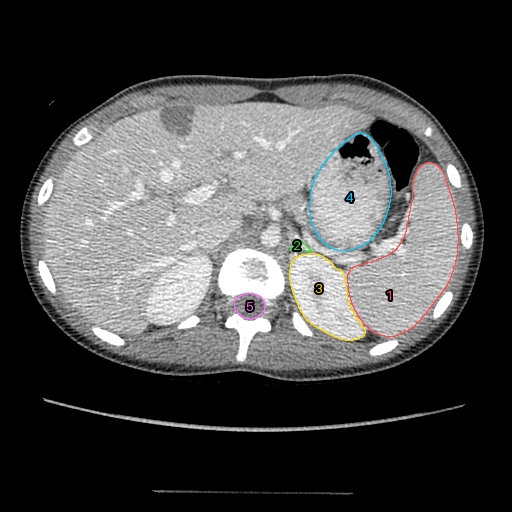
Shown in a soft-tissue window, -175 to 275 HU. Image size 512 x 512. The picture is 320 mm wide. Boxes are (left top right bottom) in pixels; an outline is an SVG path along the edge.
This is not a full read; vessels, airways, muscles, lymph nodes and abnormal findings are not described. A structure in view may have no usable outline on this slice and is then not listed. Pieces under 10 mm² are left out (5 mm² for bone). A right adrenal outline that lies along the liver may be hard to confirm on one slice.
CT, axial slice, 16-year-old female, IV and oral contrast given.
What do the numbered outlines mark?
1: spleen
2: left adrenal gland
3: left kidney
4: stomach
5: spinal canal
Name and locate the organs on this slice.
The liver is at outline M256 102L306 109L341 106L365 112L374 119L337 144L300 187L242 217L163 270L151 283L145 297L147 326L144 329L125 333L84 317L56 282L44 241L48 205L73 157L112 125L143 111L178 104L211 106Z; 156.6 cm². Right kidney: outline M195 254H205L212 262L210 281L200 305L189 315L168 325H154L148 322L146 304L154 283L178 261Z; 12.9 cm². Right adrenal gland at (200 248 218 259). Spinal canal at outline M246 293H252L260 296L265 303V307L262 313L252 319L241 316L234 308V300L238 296Z. The left kidney is at outline M308 253L323 256L343 272L349 304L365 329L362 337L352 340L340 339L314 326L303 316L292 292L289 270L296 256Z; 16.3 cm². Left adrenal gland: (290 240 312 251). Stomach: outline M359 132L372 139L383 157L390 178V202L383 223L367 243L350 250H337L326 245L314 230L309 212L310 191L326 159Z; 28.4 cm². The spleen is at outline M427 162L436 164L444 173L455 208L458 234L455 265L443 291L413 327L395 336L380 335L370 330L354 310L347 274L353 266L389 254L400 243L406 230L413 179L417 169Z; 41.5 cm². Large intestine: outline M378 118L393 122L409 130L415 136L421 150V158L415 166L411 185L398 198L394 196L393 178L384 152L368 131V126Z; 9.0 cm². Bones at (37 179 52 204); outline M40 261H43L45 263L52 276L55 286L54 292L48 289L39 274L38 265Z; (74 128 91 145); outline M93 327H98L103 330L114 333L123 340V343L118 346L104 341L94 333L92 329Z; (178 315 199 328); outline M238 248H249L267 254L281 269L284 277L283 290L274 298L269 299L270 303L268 305L260 295L253 292H244L233 297L222 292L218 284L220 269L227 255Z; outline M235 313L245 320H254L258 317H263L270 324V329L268 331H257L252 336L248 344L245 357L242 361L238 360L236 357L239 349L238 331L235 328H229L225 325L227 319Z; outline M295 312L300 316L311 331L312 334L310 336L303 335L294 327L292 319Z; outline M394 339L397 341V345L391 350L379 355H372L370 353V350L374 346Z; (425 128 431 135); outline M446 292H451V301L443 312L438 317L435 318L433 316V310L439 299Z; (447 164 460 187); (460 223 472 248). Skin surface: outline M182 74L246 78L329 74L368 76L402 91L435 117L473 176L483 216V247L465 305L450 327L429 348L405 363L378 373L326 383L282 381L245 371L202 376L161 375L126 367L90 352L51 319L32 291L20 247L22 207L38 165L53 142L71 124L113 95L145 80Z.